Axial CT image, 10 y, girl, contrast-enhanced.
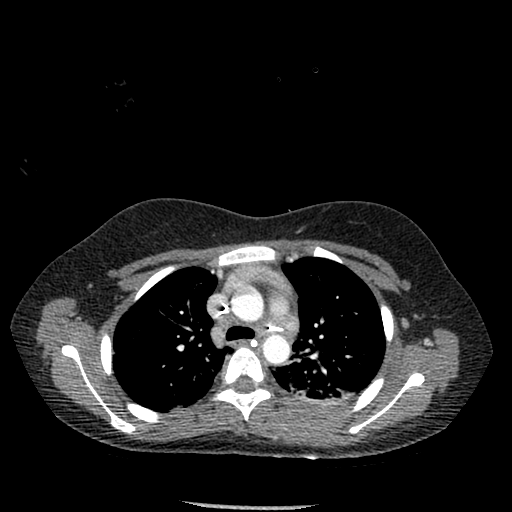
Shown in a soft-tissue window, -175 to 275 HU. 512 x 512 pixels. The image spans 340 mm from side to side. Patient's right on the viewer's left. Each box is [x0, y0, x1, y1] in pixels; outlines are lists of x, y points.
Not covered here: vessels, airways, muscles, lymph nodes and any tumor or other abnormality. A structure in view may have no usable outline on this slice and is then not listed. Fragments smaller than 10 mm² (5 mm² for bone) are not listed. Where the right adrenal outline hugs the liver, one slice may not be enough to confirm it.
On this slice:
- Vertebral canal: [233, 376, 254, 393]
- Right lung: outline 192,266 208,271 217,281 205,301 205,310 212,321 209,329 211,342 217,349 226,351 210,387 201,397 187,405 177,404 165,411 156,411 133,400 118,381 113,363 114,332 122,316 152,287 170,274 with a hole 179,343 184,345 181,352 175,347
- Left lung: outline 307,257 341,264 366,285 375,299 385,345 377,371 360,389 336,387 326,392 318,389 319,395 313,397 309,395 308,387 299,389 291,381 283,387 276,380 274,373 279,368 298,364 306,358 318,366 312,370 313,374 328,374 319,359 320,351 313,349 316,345 311,338 307,340 311,347 300,349 294,346 302,340 298,293 282,268 with a hole 321,316 325,321 315,328 313,323
- Thymus: outline 250,263 258,263 281,273 290,284 294,293 294,297 288,297 273,286 263,281 243,283 234,291 225,293 222,289 230,273 236,267 242,264
- Esophagus: [247, 337, 262, 349]
- Right breast: outline 154,199 192,200 221,208 240,215 244,229 231,241 167,249 107,266 93,266 85,260 86,244 103,224 131,206
- Left breast: outline 336,201 379,204 404,215 437,251 440,260 437,272 427,281 415,281 385,258 360,245 305,237 290,229 290,218 296,211
- Bone: outline 65,345 73,346 77,350 81,366 91,386 111,412 134,427 134,429 131,432 123,431 115,427 111,423 110,415 87,386 77,362 73,358 66,356 62,353 62,347; [100, 336, 111, 373]; [128, 404, 155, 422]; outline 168,267 171,267 172,269 170,272 136,298 136,294 141,287 155,273; [218, 246, 274, 265]; outline 227,389 233,390 236,393 244,394 251,393 258,389 262,389 266,390 270,395 267,399 262,400 256,404 250,411 247,419 245,419 241,411 232,403 218,398 218,394; [225, 347, 263, 383]; [314, 247, 340, 261]; outline 414,373 419,373 423,376 424,380 420,385 411,386 405,390 394,403 382,414 367,423 355,433 352,433 350,431 350,428 353,426 363,423 382,410 398,394 409,377; outline 378,379 382,380 382,384 378,392 366,405 357,410 355,409 354,407 357,404 363,392 373,382; [381, 307, 393, 339]
- Body surface (skin): outline 156,198 193,200 251,216 270,216 342,200 373,202 402,213 432,242 475,304 487,330 491,345 489,358 467,399 437,433 401,449 352,459 125,451 73,429 52,410 28,372 12,332 14,312 31,284 55,258 120,211